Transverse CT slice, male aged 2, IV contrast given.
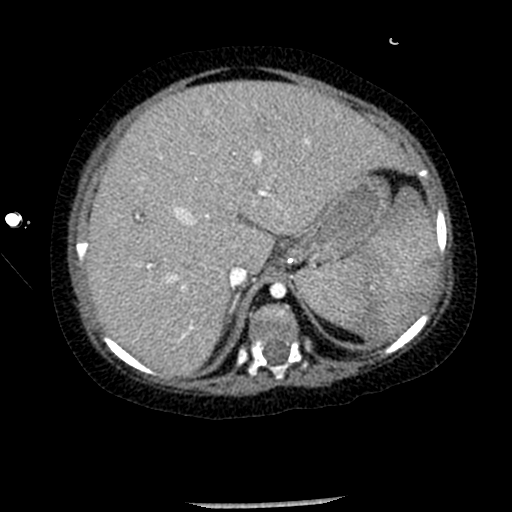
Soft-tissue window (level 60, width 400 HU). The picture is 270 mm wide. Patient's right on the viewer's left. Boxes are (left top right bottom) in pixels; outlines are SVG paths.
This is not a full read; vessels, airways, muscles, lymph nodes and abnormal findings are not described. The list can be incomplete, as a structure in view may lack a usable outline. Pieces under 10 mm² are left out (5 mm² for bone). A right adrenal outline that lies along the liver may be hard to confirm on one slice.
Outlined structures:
Liver at outline M244 81L293 84L341 103L390 136L405 154L411 169L407 171L381 165L362 170L327 201L305 227L293 232L275 231L230 201L237 225L269 237L274 245L253 275L242 263H233L229 267L226 274L229 298L209 354L194 371L173 375L146 363L120 344L98 318L87 276V236L92 206L116 146L148 108L189 88Z; 146.2 cm². Right adrenal gland: (229 291 241 314). Spinal canal at outline M276 338L281 339L288 346V351L285 357L276 361L269 359L264 354L263 351L264 346L270 340Z. The stomach is at outline M367 170L378 172L390 187L391 204L382 223L363 243L338 259L311 266L286 265L283 257L290 245L341 190Z; 15.6 cm². Spleen at outline M404 187L413 189L425 208L436 249L435 279L424 308L404 331L394 337L373 338L317 313L301 296L295 277L302 269L336 262L364 245L385 222L398 192Z; 33.6 cm². Bones: (76 243 87 258); outline M106 338L115 342L123 350L151 372L150 373L138 369L124 361L110 348L105 340Z; (239 350 245 363); (249 342 266 373); (270 364 287 378); (288 343 300 362); (301 361 307 369); (304 339 311 351); outline M422 316H425V322L412 338L393 351H386Z; (419 170 427 176); (436 212 446 249). Skin surface at outline M248 45L288 47L327 58L393 94L420 116L451 166L469 216L477 260L473 312L458 345L434 369L348 403L233 419H205L150 409L99 386L80 365L62 333L50 284V236L58 187L83 130L110 96L131 77L180 53Z.